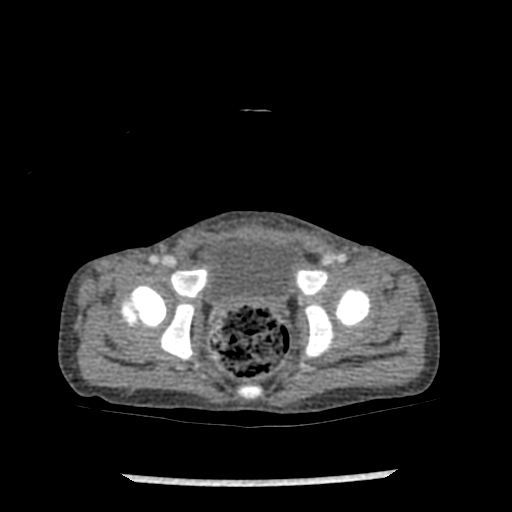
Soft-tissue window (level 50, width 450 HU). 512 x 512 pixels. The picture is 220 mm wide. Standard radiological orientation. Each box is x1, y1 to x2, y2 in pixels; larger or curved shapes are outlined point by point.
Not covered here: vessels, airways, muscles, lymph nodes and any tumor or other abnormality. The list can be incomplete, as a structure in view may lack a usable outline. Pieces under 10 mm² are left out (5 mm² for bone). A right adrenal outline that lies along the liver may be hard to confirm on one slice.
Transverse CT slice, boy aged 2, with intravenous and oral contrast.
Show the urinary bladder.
Outline [229, 240, 289, 242, 301, 248, 301, 261, 295, 270, 291, 291, 284, 301, 278, 303, 249, 297, 227, 298, 213, 304, 206, 301, 211, 273, 205, 260, 205, 249, 210, 244]; about 9.8 cm² on this slice.
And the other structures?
- Rectum: outline [241, 301, 261, 302, 276, 308, 287, 318, 292, 329, 293, 350, 288, 361, 276, 374, 263, 381, 236, 383, 230, 380, 216, 367, 208, 350, 208, 334, 217, 313, 224, 306]; about 10.6 cm² on this slice
- Right femoral head: x1=122 y1=285 x2=166 y2=326; about 2.6 cm² on this slice
- Left femoral head: x1=337 y1=290 x2=369 y2=325; about 1.7 cm² on this slice
- Other bones: x1=161 y1=304 x2=193 y2=358; x1=171 y1=269 x2=206 y2=297; x1=240 y1=387 x2=259 y2=396; x1=297 y1=270 x2=327 y2=294; x1=306 y1=305 x2=332 y2=356
- Outer skin contour: outline [236, 210, 289, 214, 396, 256, 414, 268, 429, 289, 439, 324, 439, 359, 429, 384, 422, 391, 399, 399, 371, 401, 303, 415, 144, 409, 109, 403, 79, 393, 66, 380, 58, 357, 62, 302, 75, 273, 85, 264, 107, 254, 151, 244, 199, 220]